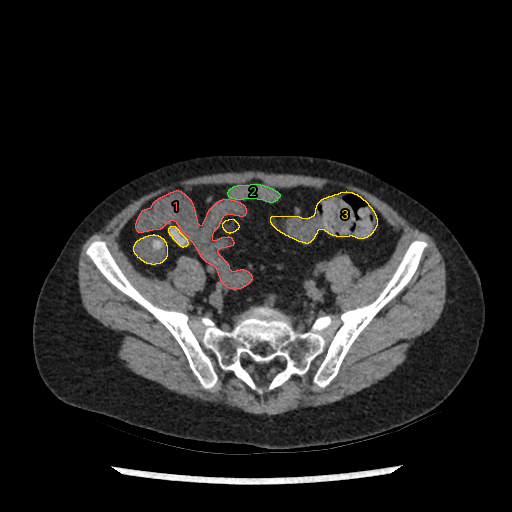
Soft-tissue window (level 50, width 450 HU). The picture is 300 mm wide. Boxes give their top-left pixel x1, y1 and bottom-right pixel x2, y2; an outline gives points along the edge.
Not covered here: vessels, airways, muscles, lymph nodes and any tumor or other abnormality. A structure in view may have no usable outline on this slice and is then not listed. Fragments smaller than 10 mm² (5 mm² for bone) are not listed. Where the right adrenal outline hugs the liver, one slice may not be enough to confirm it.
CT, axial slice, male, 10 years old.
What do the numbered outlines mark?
1: small intestine
2: urinary bladder
3: large intestine
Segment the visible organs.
Small intestine: outline [176, 190, 191, 200, 200, 225, 208, 210, 219, 200, 235, 200, 245, 206, 246, 213, 243, 216, 224, 215, 213, 232, 212, 239, 228, 236, 232, 238, 233, 245, 222, 247, 217, 251, 232, 271, 243, 269, 251, 274, 252, 279, 248, 284, 236, 289, 224, 285, 216, 268, 200, 256, 193, 243, 173, 220, 160, 229, 143, 232, 136, 230, 135, 223, 141, 211, 149, 208, 158, 198]
Large intestine: x1=133 y1=234 x2=167 y2=264; x1=168 y1=226 x2=188 y2=247; x1=222 y1=219 x2=239 y2=233; outline [346, 191, 360, 196, 376, 215, 377, 225, 367, 237, 336, 236, 319, 229, 314, 238, 305, 243, 280, 232, 270, 222, 271, 216, 308, 218, 314, 214, 316, 205, 321, 199]
Urinary bladder: x1=227 y1=184 x2=280 y2=202
Skeleton: outline [98, 241, 105, 244, 120, 271, 144, 299, 154, 307, 165, 311, 179, 312, 187, 317, 186, 323, 201, 351, 208, 358, 216, 376, 215, 383, 212, 386, 205, 387, 201, 383, 190, 367, 182, 347, 172, 333, 148, 309, 116, 287, 101, 272, 87, 253, 88, 248]; outline [204, 318, 210, 320, 214, 328, 228, 333, 231, 333, 240, 322, 252, 318, 267, 323, 273, 321, 283, 322, 296, 334, 317, 334, 324, 341, 321, 350, 309, 361, 309, 365, 303, 373, 292, 373, 286, 380, 271, 389, 270, 385, 274, 378, 288, 366, 288, 360, 284, 355, 276, 354, 267, 360, 256, 360, 247, 351, 242, 351, 238, 355, 238, 349, 245, 347, 242, 343, 229, 335, 215, 338, 210, 332, 206, 342, 215, 346, 222, 354, 221, 363, 227, 367, 238, 360, 241, 368, 251, 379, 254, 385, 252, 388, 232, 369, 222, 367, 216, 353, 206, 345, 204, 336, 210, 326, 202, 321] with a hole [308, 335, 319, 340, 320, 349, 307, 359, 308, 365, 304, 370, 300, 371, 293, 366, 287, 354, 279, 350, 293, 343, 298, 336, 305, 337] with a hole [258, 336, 268, 341, 278, 351, 266, 358, 252, 354, 249, 350, 251, 345, 248, 341, 250, 339, 254, 341]; x1=313 y1=316 x2=330 y2=329; outline [415, 241, 425, 242, 426, 245, 422, 250, 413, 275, 378, 310, 358, 334, 346, 352, 337, 373, 327, 384, 320, 386, 314, 379, 326, 358, 334, 337, 344, 324, 341, 318, 342, 314, 372, 304, 385, 289, 409, 247]
Outer skin contour: outline [214, 155, 299, 155, 344, 162, 386, 181, 425, 207, 447, 227, 468, 255, 479, 277, 484, 323, 469, 368, 442, 403, 417, 421, 370, 439, 295, 449, 265, 449, 179, 439, 142, 429, 74, 407, 48, 387, 34, 355, 34, 313, 44, 281, 73, 232, 108, 196, 132, 180, 174, 162]